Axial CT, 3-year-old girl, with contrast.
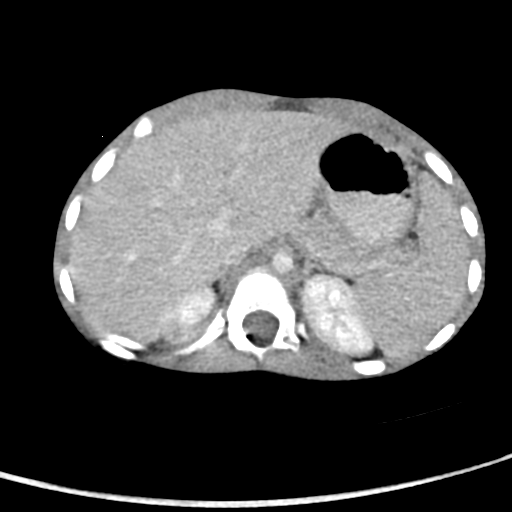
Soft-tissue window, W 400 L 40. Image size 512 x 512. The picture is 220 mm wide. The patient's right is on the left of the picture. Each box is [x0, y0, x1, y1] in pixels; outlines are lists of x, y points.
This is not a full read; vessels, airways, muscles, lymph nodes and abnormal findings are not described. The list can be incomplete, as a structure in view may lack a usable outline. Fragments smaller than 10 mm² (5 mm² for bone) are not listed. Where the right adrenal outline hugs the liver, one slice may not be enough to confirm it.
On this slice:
[{"structure": "liver", "location": ["outline 262,111 312,114 359,129 339,133 318,149 313,166 313,195 303,214 288,229 262,244 233,243 207,282 188,290 170,307 155,340 143,341 95,322 78,295 70,268 74,228 90,193 129,147 170,125 204,115"]},
{"structure": "right kidney", "location": ["[163, 288, 215, 340]"]},
{"structure": "right adrenal gland", "location": ["[210, 269, 226, 293]"]},
{"structure": "spinal canal", "location": ["[243, 310, 277, 341]"]},
{"structure": "pancreas", "location": ["outline 315,216 322,216 329,220 339,231 348,250 356,256 364,256 400,243 413,244 416,248 415,252 406,265 377,277 355,279 341,275 334,270 330,261 318,257 313,243 302,232 302,221"]},
{"structure": "left kidney", "location": ["outline 315,274 335,276 343,280 351,289 373,343 371,351 366,355 352,356 336,351 325,344 311,328 302,308 301,291 305,281"]},
{"structure": "left adrenal gland", "location": ["[303, 258, 322, 275]"]},
{"structure": "stomach", "location": ["outline 351,131 370,134 395,148 409,161 415,178 416,206 409,229 396,241 364,254 350,250 333,220 315,166 316,157 327,142"]},
{"structure": "spleen", "location": ["outline 420,172 434,176 456,207 467,241 466,281 455,311 443,325 414,348 389,356 379,349 366,323 354,285 404,268 418,252"]},
{"structure": "skeleton", "location": ["[59, 268, 73, 302]", "[65, 196, 80, 229]", "[92, 149, 114, 181]", "outline 108,334 114,334 127,338 138,343 141,347 134,348 123,345 122,347 130,352 133,356 130,358 126,358 116,355 106,349 102,343 102,341 107,338", "[134, 118, 151, 137]", "outline 220,311 221,316 224,320 221,332 209,344 201,348 196,348 189,352 181,352 196,342 205,333 208,326", "outline 258,269 274,277 285,292 287,302 294,313 293,332 299,346 295,352 272,346 279,328 279,319 266,309 255,309 248,312 241,324 248,341 257,348 266,349 261,357 252,351 238,349 228,336 227,310 236,288 244,277", "[354, 361, 384, 374]", "[425, 152, 452, 183]", "[426, 324, 454, 350]", "[460, 206, 477, 236]", "[468, 260, 481, 291]"]},
{"structure": "outer skin contour", "location": ["outline 214,88 358,100 409,127 452,165 469,190 481,219 485,273 475,309 445,345 404,369 364,380 312,383 257,376 194,380 121,365 104,356 81,335 58,298 53,278 56,231 73,186 93,158 135,118 179,96"]}]